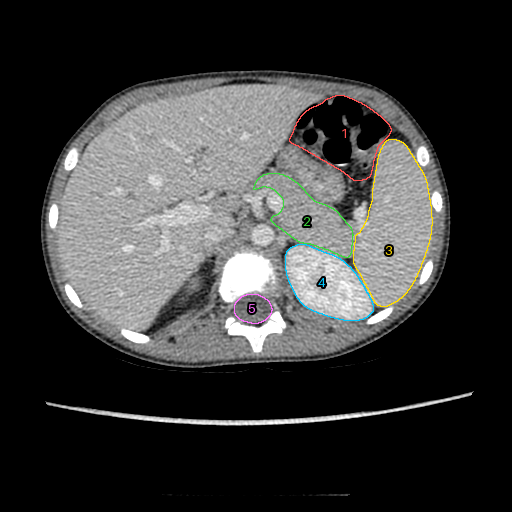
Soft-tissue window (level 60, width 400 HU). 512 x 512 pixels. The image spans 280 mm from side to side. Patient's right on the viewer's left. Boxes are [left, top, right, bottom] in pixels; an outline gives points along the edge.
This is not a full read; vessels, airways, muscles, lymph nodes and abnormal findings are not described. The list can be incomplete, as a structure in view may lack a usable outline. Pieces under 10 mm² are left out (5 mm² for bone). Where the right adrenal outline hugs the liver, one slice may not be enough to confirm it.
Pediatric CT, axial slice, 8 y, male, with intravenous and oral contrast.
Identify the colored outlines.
1: large intestine
2: pancreas
3: spleen
4: left kidney
5: spinal canal
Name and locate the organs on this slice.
Liver: outline 254,84 297,88 320,95 322,99 299,114 282,145 244,190 227,227 210,252 164,303 152,322 135,331 104,317 72,283 59,246 64,190 84,149 108,125 137,106 221,86. Spinal canal: [234, 294, 272, 323]. Pancreas: outline 267,173 288,176 315,201 339,213 351,227 353,234 351,253 348,257 309,243 299,242 270,220 281,210 282,198 269,187 253,189 256,180. Stomach: outline 285,146 293,146 299,149 314,160 341,175 344,180 344,195 342,199 337,202 321,201 314,197 295,178 281,169 277,165 276,159 279,151. The left kidney is at outline 297,244 306,244 332,254 350,266 368,293 373,311 363,319 343,320 304,306 296,297 285,270 286,251. Large intestine: outline 335,95 344,95 361,102 380,115 391,128 389,135 377,148 371,174 366,179 353,180 289,141 300,116 309,108. Spleen at outline 388,139 403,142 422,170 427,182 432,225 427,250 412,285 397,301 380,306 374,302 353,263 353,250 355,235 367,218 372,200 378,154. Bones at [49, 204, 58, 227]; [64, 149, 77, 170]; [65, 284, 81, 307]; [121, 329, 148, 343]; [219, 253, 273, 301]; outline 274,312 279,312 281,318 285,323 285,326 282,329 281,333 269,333 263,341 261,350 258,352 255,352 252,349 249,340 244,335 229,334 228,329 225,326 225,321 229,317 232,317 235,321 239,322 242,325 251,326 257,329 264,325; [368, 307, 392, 323]; [417, 146, 428, 165]; [419, 261, 432, 283]; [431, 192, 442, 211]. Skin surface at outline 230,70 306,72 373,85 395,98 411,114 433,146 449,198 449,243 445,263 425,301 379,339 345,355 320,361 168,367 131,357 106,345 82,328 57,298 42,252 41,215 50,175 71,136 104,101 129,86 170,76.